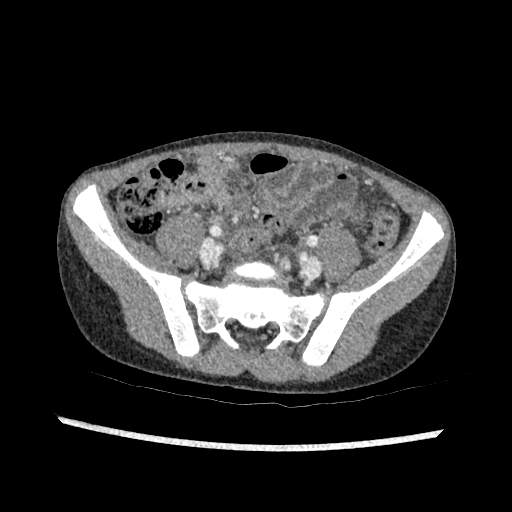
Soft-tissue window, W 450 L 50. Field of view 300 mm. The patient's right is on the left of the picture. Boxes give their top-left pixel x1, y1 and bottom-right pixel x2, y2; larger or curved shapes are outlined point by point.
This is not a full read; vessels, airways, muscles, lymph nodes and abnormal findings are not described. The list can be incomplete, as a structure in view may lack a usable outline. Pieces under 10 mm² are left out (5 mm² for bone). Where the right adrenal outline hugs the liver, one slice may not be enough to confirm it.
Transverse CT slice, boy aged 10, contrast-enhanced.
Outlined structures:
| Structure | Location |
|---|---|
| Large intestine | outline [165, 157, 180, 158, 184, 162, 185, 168, 178, 180, 176, 190, 164, 200, 161, 227, 151, 235, 142, 236, 131, 233, 124, 226, 118, 211, 116, 199, 118, 190, 125, 179]; outline [267, 212, 274, 213, 282, 219, 284, 224, 284, 232, 281, 234, 271, 235, 266, 241, 252, 251, 246, 253, 243, 252, 238, 247, 238, 242, 241, 236, 249, 227, 253, 226, 258, 221, 262, 214]; x1=364 y1=209 x2=399 y2=257 |
| Small intestine | outline [259, 152, 278, 154, 295, 162, 313, 161, 352, 175, 357, 180, 356, 198, 365, 206, 366, 215, 358, 221, 327, 217, 304, 226, 289, 226, 279, 214, 260, 209, 261, 179, 258, 176, 231, 169, 226, 171, 223, 183, 231, 194, 245, 193, 249, 196, 248, 219, 214, 202, 165, 206, 165, 201, 179, 189, 181, 179, 197, 170, 196, 160, 199, 157, 207, 155, 244, 164] |
| Bones | outline [93, 184, 114, 233, 133, 257, 147, 268, 181, 279, 180, 291, 199, 346, 198, 351, 192, 356, 183, 356, 176, 350, 159, 298, 153, 288, 137, 270, 111, 248, 105, 246, 99, 238, 96, 239, 95, 234, 74, 212, 73, 205, 79, 193]; outline [192, 281, 219, 288, 232, 283, 253, 288, 273, 287, 290, 297, 319, 294, 324, 299, 324, 305, 300, 340, 282, 340, 275, 348, 267, 347, 280, 332, 275, 321, 249, 327, 236, 318, 228, 318, 223, 325, 238, 346, 234, 348, 217, 332, 207, 332, 201, 328, 196, 306, 185, 293, 186, 286]; x1=234 y1=262 x2=276 y2=279; outline [424, 211, 431, 214, 441, 226, 443, 237, 413, 265, 376, 290, 353, 311, 321, 365, 309, 365, 305, 362, 303, 353, 322, 321, 331, 297, 340, 292, 360, 291, 384, 276, 405, 251] |
| Skin surface | outline [236, 131, 295, 134, 337, 144, 421, 186, 444, 206, 455, 237, 453, 291, 434, 337, 404, 370, 380, 383, 335, 394, 266, 394, 148, 373, 110, 359, 81, 333, 64, 295, 56, 253, 60, 208, 71, 184, 86, 170, 100, 164, 186, 138] |